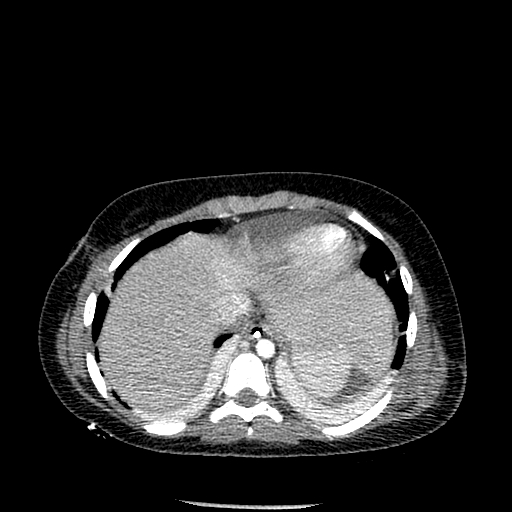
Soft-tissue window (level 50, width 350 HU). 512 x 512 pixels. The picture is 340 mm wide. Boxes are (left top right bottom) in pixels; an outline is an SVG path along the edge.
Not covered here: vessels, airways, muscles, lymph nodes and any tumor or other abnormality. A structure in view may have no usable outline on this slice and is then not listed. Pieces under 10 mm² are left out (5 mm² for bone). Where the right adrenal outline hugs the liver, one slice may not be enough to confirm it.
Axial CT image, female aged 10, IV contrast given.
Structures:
Spinal canal at (236 389 257 406). Right lung: outline M100 296H104L107 299V306L105 309V313L101 322L99 332L96 336H94L92 332V323L94 321V314L96 312V304Z; outline M197 220H215L217 224L208 231H195L190 229L183 233H179L168 241L148 250L135 260L121 275L118 277L116 275L119 266L136 246L143 240L161 230L177 226L186 222H194Z. Left lung: outline M374 239L379 240L393 257V262L383 270V277L386 283L397 278L400 280L407 297V319L405 321L399 318L392 298L376 276L368 274L362 268V258L370 248Z. The heart is at outline M304 209L328 212L351 224L361 236L363 250L353 268L328 288L306 298L285 300L266 290L250 271L238 247L237 231L239 225L249 219Z. Esophagus: (244 323 265 342). Right breast: outline M170 181L184 182L183 192L172 204L154 217L106 241L92 242L88 239V230L92 222L114 200L131 190Z. The left breast is at outline M347 179L366 182L396 195L419 217L427 228L429 236L421 240H415L398 235L389 229L337 190L338 183Z. The liver is at outline M193 234L219 238L233 249L251 281V299L242 317L213 340L205 378L198 392L176 409L143 411L124 401L108 380L98 352L100 331L113 292L123 274L145 255Z; outline M357 273L376 283L391 313V352L381 370L372 377L362 373L346 349L303 347L285 339L267 321L260 300L265 294L281 302H305Z. Spleen at (291 351 351 400). Bones: (83 294 95 324); outline M88 354H90L93 357L98 367L99 373L105 382V396L99 392L90 376L86 361Z; outline M134 240H137V242L121 262L113 269H109L110 264L114 258L129 243Z; (145 422 184 435); outline M230 400L235 404L245 408L253 407L260 402H265L277 411L281 417V420L276 421L266 414H259L255 415L249 421H246L237 414H227L215 422L212 421L210 418L212 413Z; (222 354 269 396); outline M385 398L387 400L386 406L374 418L357 429L342 435L329 436L324 433L323 431L325 428L335 427L345 424L349 421H354Z; outline M353 212L357 213L371 224L380 233L381 237L380 238L375 236L362 225L350 219L349 216Z; (400 267 412 292); (406 313 417 345). The skin surface is at outline M251 172H318L354 178L400 198L422 220L451 280L465 341L467 372L463 396L455 412L439 428L410 443L365 453L272 459L170 455L133 447L96 431L57 397L40 360V313L54 276L72 246L98 214L122 194L148 184Z.